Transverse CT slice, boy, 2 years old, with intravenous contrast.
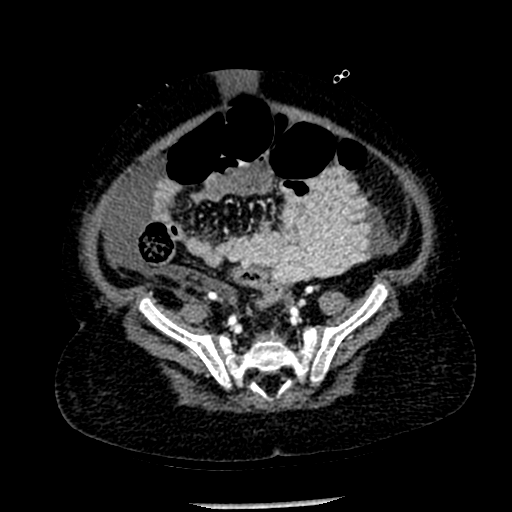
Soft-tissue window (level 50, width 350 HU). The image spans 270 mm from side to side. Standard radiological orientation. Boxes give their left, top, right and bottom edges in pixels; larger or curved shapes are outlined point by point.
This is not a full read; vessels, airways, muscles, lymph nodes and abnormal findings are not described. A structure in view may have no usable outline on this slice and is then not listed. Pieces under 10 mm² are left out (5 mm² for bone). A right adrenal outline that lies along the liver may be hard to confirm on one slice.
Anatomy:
- Large intestine: left=136, top=220, right=176, bottom=267; outline (216, 111) (221, 112) (225, 123) (220, 156) (211, 173) (199, 183) (182, 184) (170, 179) (166, 174) (169, 147) (183, 134) (201, 124); left=230, top=264, right=269, bottom=289; 14.1 cm²
- Small intestine: outline (240, 91) (264, 99) (273, 115) (276, 111) (286, 114) (289, 127) (298, 120) (308, 120) (332, 130) (338, 141) (347, 136) (366, 146) (367, 164) (356, 176) (371, 210) (374, 241) (369, 260) (358, 262) (334, 276) (295, 282) (269, 281) (271, 270) (252, 262) (243, 268) (239, 261) (230, 262) (225, 257) (216, 267) (208, 266) (201, 256) (193, 255) (174, 238) (165, 220) (152, 218) (152, 194) (161, 178) (180, 185) (187, 194) (204, 187) (222, 156) (225, 100) with a hole (272, 186) (280, 191) (283, 198) (278, 226) (276, 228) (272, 220) (264, 220) (252, 232) (220, 243) (196, 238) (170, 213) (181, 191) (198, 205) (202, 200) (216, 204) (225, 195) (263, 196); 65.1 cm²
- Rectum: left=253, top=283, right=284, bottom=311; 1.6 cm²
- Bones: outline (146, 298) (161, 314) (178, 327) (191, 334) (207, 335) (210, 337) (211, 342) (223, 363) (229, 386) (220, 383) (202, 359) (188, 345) (161, 330) (146, 316) (140, 308) (141, 302); outline (379, 284) (386, 291) (385, 297) (366, 319) (343, 337) (319, 382) (313, 383) (310, 379) (313, 359) (310, 358) (309, 366) (301, 375) (296, 372) (291, 363) (284, 363) (275, 369) (266, 370) (254, 365) (244, 369) (242, 384) (239, 386) (236, 383) (226, 365) (226, 358) (229, 355) (224, 352) (220, 337) (229, 341) (228, 348) (233, 355) (248, 354) (254, 344) (265, 342) (282, 342) (291, 353) (294, 353) (305, 348) (304, 334) (312, 328) (316, 335) (315, 343) (310, 347) (313, 358) (321, 348) (325, 330) (337, 327) (349, 319); left=250, top=383, right=265, bottom=396; left=280, top=382, right=289, bottom=392
- Skin surface: outline (221, 69) (286, 70) (340, 85) (386, 120) (434, 177) (447, 202) (457, 234) (460, 253) (457, 304) (476, 358) (471, 391) (447, 417) (421, 429) (348, 451) (245, 463) (208, 463) (156, 457) (114, 447) (80, 433) (62, 415) (55, 396) (55, 372) (74, 324) (62, 287) (61, 250) (68, 215) (78, 188) (105, 141) (138, 105) (177, 80)